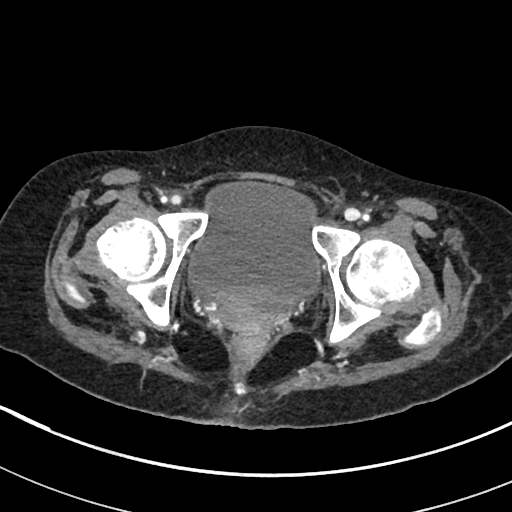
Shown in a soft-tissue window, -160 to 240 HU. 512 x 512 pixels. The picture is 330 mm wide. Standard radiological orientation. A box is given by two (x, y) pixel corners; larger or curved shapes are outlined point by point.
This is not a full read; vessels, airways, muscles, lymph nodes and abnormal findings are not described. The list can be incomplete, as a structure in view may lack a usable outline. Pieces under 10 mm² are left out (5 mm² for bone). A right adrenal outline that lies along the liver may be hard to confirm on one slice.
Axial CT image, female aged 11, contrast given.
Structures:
Head of the right femur at outline (66, 281) (71, 283) (79, 294) (85, 298) (84, 302) (77, 301) (67, 294) (63, 286) (64, 282); outline (136, 218) (143, 218) (158, 228) (165, 243) (165, 254) (161, 266) (152, 276) (140, 281) (128, 281) (118, 277) (102, 265) (96, 254) (97, 241) (113, 225) (123, 220). Bladder at outline (240, 181) (289, 188) (312, 202) (315, 217) (309, 240) (317, 257) (318, 276) (311, 290) (290, 300) (242, 292) (230, 293) (220, 300) (208, 300) (191, 290) (191, 255) (210, 220) (205, 207) (206, 196) (219, 184). Uterus with cervix at outline (233, 294) (297, 303) (292, 317) (284, 323) (267, 331) (248, 335) (216, 327) (204, 309) (204, 302) (222, 302). Rectum: (233, 336)-(260, 365). Head of the left femur: outline (373, 240) (386, 240) (397, 244) (409, 257) (419, 279) (411, 299) (373, 305) (362, 301) (351, 291) (346, 278) (347, 267) (357, 249); outline (434, 307) (437, 307) (440, 315) (440, 329) (437, 335) (430, 341) (422, 345) (409, 345) (404, 343) (403, 340) (405, 336) (422, 321) (422, 314) (428, 312). Remaining bones at outline (181, 212) (204, 213) (207, 215) (207, 223) (203, 233) (193, 239) (185, 249) (169, 291) (169, 320) (166, 325) (160, 325) (150, 319) (141, 303) (128, 292) (127, 287) (132, 284) (154, 282) (165, 275) (172, 260) (174, 241) (166, 234) (158, 218) (165, 214); (236, 384)-(244, 393); outline (316, 226) (349, 230) (359, 236) (358, 242) (341, 258) (338, 269) (339, 278) (343, 290) (355, 304) (368, 307) (374, 306) (380, 311) (378, 316) (357, 327) (347, 337) (335, 342) (330, 340) (330, 334) (335, 319) (336, 300) (328, 263) (316, 250) (312, 241) (312, 231). Body surface (skin) at outline (241, 126) (272, 126) (304, 132) (404, 176) (479, 194) (509, 208) (510, 360) (468, 386) (394, 415) (329, 427) (240, 429) (167, 419) (114, 405) (88, 395) (26, 359) (1, 349) (0, 217) (37, 172) (72, 154) (96, 150) (155, 150).